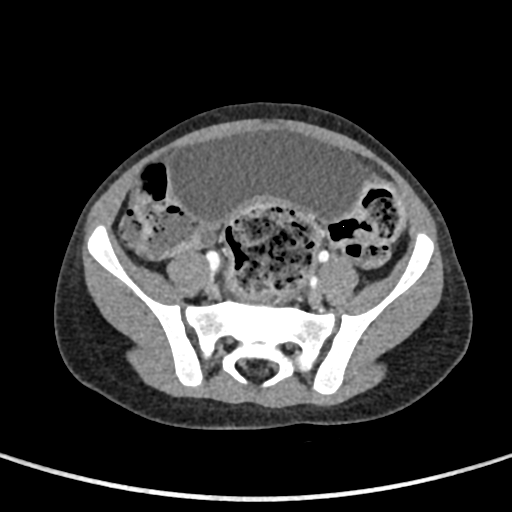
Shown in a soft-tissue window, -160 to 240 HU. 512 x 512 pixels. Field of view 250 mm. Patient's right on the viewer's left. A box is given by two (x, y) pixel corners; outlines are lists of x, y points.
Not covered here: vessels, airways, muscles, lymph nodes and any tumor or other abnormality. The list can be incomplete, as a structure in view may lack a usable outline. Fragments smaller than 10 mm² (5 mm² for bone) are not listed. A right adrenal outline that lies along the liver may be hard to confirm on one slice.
Axial CT, 5 y, girl, with contrast.
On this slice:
Large intestine: outline (151, 161) (164, 163) (171, 199) (190, 217) (215, 229) (216, 239) (211, 246) (187, 248) (166, 259) (150, 260) (120, 240) (118, 225) (128, 205) (130, 187) (141, 168); outline (373, 176) (384, 178) (394, 186) (404, 207) (405, 224) (392, 244) (390, 258) (375, 269) (364, 270) (329, 242) (325, 227) (356, 209); 24.1 cm². Urinary bladder: outline (266, 126) (306, 132) (349, 151) (361, 164) (366, 178) (355, 207) (345, 215) (325, 221) (289, 203) (257, 199) (227, 219) (210, 224) (196, 219) (176, 202) (167, 167) (172, 152) (205, 138); 34.5 cm². Rectum: outline (258, 201) (277, 202) (299, 210) (315, 223) (319, 231) (319, 244) (310, 275) (305, 284) (286, 299) (246, 299) (230, 292) (225, 282) (229, 253) (222, 228) (234, 215); 18.8 cm². Bones: outline (98, 226) (105, 228) (117, 261) (126, 275) (146, 296) (164, 305) (179, 306) (185, 336) (195, 353) (201, 372) (201, 381) (197, 385) (185, 385) (181, 382) (176, 373) (174, 357) (166, 333) (150, 307) (126, 283) (105, 268) (90, 253) (88, 240); outline (226, 301) (250, 306) (296, 308) (317, 315) (333, 314) (334, 321) (309, 368) (301, 367) (299, 357) (303, 350) (298, 343) (280, 342) (274, 347) (291, 363) (291, 374) (265, 386) (264, 383) (279, 372) (279, 364) (266, 357) (245, 356) (238, 358) (233, 365) (244, 383) (223, 368) (224, 358) (243, 343) (230, 334) (221, 335) (207, 356) (200, 346) (195, 328) (186, 317) (189, 306) (210, 306); outline (419, 234) (426, 235) (433, 243) (433, 250) (425, 269) (406, 290) (386, 305) (367, 325) (350, 354) (341, 383) (336, 390) (328, 394) (320, 393) (314, 388) (314, 381) (339, 331) (342, 316) (365, 313) (377, 306) (391, 293) (406, 270). Skin surface: outline (249, 102) (313, 106) (358, 125) (410, 171) (445, 221) (469, 291) (469, 342) (459, 362) (438, 385) (396, 413) (348, 425) (298, 425) (239, 431) (181, 429) (136, 415) (89, 389) (71, 373) (60, 354) (54, 329) (56, 285) (72, 232) (90, 197) (121, 163) (176, 124) (208, 110).